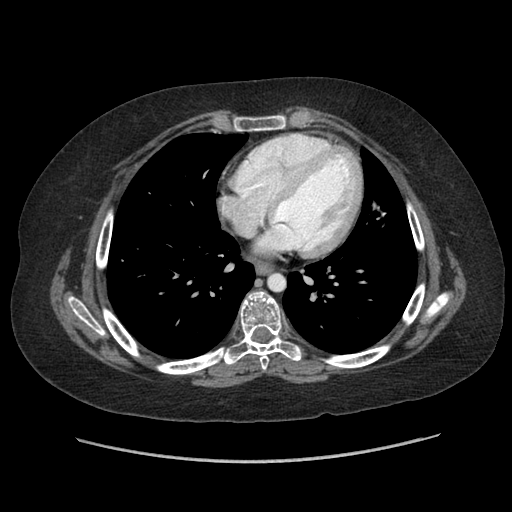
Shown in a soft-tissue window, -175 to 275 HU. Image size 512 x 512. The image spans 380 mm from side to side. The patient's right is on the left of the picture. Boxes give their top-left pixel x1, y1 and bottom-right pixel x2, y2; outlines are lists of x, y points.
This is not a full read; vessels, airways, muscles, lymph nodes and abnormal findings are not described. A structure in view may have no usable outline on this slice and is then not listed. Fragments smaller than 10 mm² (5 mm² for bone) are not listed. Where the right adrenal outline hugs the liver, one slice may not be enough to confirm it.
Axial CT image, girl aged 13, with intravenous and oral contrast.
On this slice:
| Label | Position |
|---|---|
| Right breast | outline [201, 84, 222, 84, 227, 97, 226, 104, 176, 121, 121, 159, 111, 160, 106, 157, 89, 137, 89, 128, 94, 121, 127, 102, 169, 88] |
| Right lung | outline [201, 133, 242, 134, 246, 137, 219, 174, 215, 186, 215, 211, 220, 228, 237, 243, 240, 258, 253, 267, 255, 277, 239, 303, 231, 326, 216, 344, 193, 357, 169, 357, 141, 343, 114, 310, 108, 297, 108, 257, 118, 206, 132, 179, 169, 142, 187, 134] with a hole [229, 261, 236, 266, 224, 273, 223, 268] |
| Heart | outline [286, 130, 322, 130, 343, 138, 359, 154, 362, 169, 361, 207, 350, 232, 332, 252, 304, 264, 272, 261, 248, 252, 224, 230, 216, 207, 218, 181, 230, 159, 253, 140] |
| Spinal canal | x1=252 y1=327 x2=269 y2=342 |
| Esophagus | x1=255 y1=262 x2=274 y2=275 |
| Left lung | outline [364, 149, 383, 165, 397, 187, 415, 248, 417, 275, 405, 308, 385, 335, 357, 351, 333, 353, 317, 347, 296, 330, 284, 310, 282, 298, 290, 273, 299, 273, 302, 280, 312, 286, 314, 280, 306, 274, 306, 267, 334, 252, 354, 229, 364, 200, 361, 154] with a hole [372, 201, 387, 213, 383, 218, 375, 219, 378, 213, 371, 210] with a hole [329, 265, 336, 275, 333, 280, 325, 275] with a hole [312, 291, 318, 293, 314, 302, 309, 300] with a hole [323, 293, 335, 296, 326, 298, 321, 295] |
| Left breast | outline [320, 78, 369, 86, 405, 103, 439, 132, 447, 146, 446, 154, 426, 167, 409, 165, 353, 123, 313, 107, 308, 102, 307, 90] |
| Bones | outline [69, 296, 74, 296, 85, 305, 91, 313, 92, 317, 102, 326, 104, 332, 103, 334, 94, 333, 90, 329, 89, 325, 72, 310, 72, 308, 66, 302]; outline [109, 214, 111, 214, 112, 219, 111, 235, 109, 238, 109, 245, 107, 251, 107, 260, 105, 265, 100, 267, 96, 262, 96, 250, 104, 221]; outline [104, 310, 110, 312, 129, 334, 136, 345, 137, 355, 133, 355, 127, 351, 112, 335, 104, 319]; outline [259, 291, 265, 291, 274, 300, 281, 315, 279, 339, 295, 344, 301, 352, 299, 359, 290, 359, 280, 351, 273, 351, 265, 355, 269, 362, 266, 369, 260, 367, 256, 353, 246, 353, 232, 363, 226, 363, 222, 355, 215, 363, 189, 373, 173, 374, 158, 368, 169, 362, 211, 354, 233, 344, 238, 339, 242, 340, 245, 334, 239, 315, 243, 301, 247, 294] with a hole [262, 325, 275, 336, 267, 344, 253, 342, 250, 338, 253, 330]; x1=233 y1=115 x2=286 y2=132; outline [382, 346, 388, 347, 386, 352, 376, 360, 362, 366, 340, 367, 333, 365, 327, 361, 335, 356, 356, 354]; outline [421, 285, 423, 285, 422, 303, 416, 316, 411, 322, 408, 323, 403, 317, 404, 312, 415, 291]; outline [409, 205, 413, 208, 415, 212, 423, 236, 423, 246, 420, 249, 416, 246, 414, 240, 408, 216]; outline [443, 294, 445, 294, 447, 297, 446, 302, 437, 311, 429, 315, 428, 309, 434, 302, 436, 303, 438, 297] |
| Skin surface | outline [298, 76, 348, 80, 397, 98, 432, 125, 467, 170, 489, 214, 504, 270, 503, 315, 486, 361, 468, 377, 428, 397, 354, 413, 256, 423, 167, 421, 134, 414, 121, 415, 83, 403, 49, 383, 33, 368, 18, 345, 12, 327, 10, 303, 21, 260, 18, 239, 20, 216, 31, 189, 50, 161, 92, 121, 145, 94, 193, 84] |